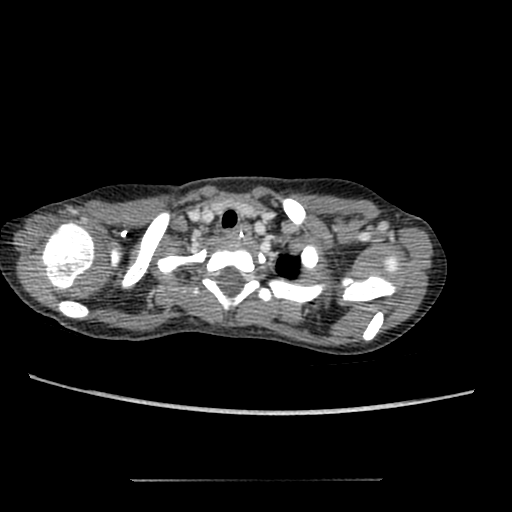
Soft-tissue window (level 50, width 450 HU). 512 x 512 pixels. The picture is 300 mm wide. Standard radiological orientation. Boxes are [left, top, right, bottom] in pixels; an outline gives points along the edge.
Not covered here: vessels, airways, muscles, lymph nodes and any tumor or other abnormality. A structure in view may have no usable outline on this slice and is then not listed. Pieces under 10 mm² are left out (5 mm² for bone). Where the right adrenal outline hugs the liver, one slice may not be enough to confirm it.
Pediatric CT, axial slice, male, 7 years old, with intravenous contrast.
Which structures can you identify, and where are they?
| Organ or tissue | Where |
|---|---|
| Vertebral canal | [216, 266, 244, 294] |
| Left lung | [276, 256, 299, 278] |
| Esophagus | [227, 222, 251, 240] |
| Bone | [42, 223, 93, 288]; [59, 301, 87, 317]; [111, 250, 118, 265]; outline 162,213 168,214 168,223 163,235 153,252 146,270 137,281 129,286 124,286 122,284 122,281 127,271 135,262 138,256 142,238 146,230 154,219; outline 203,249 206,251 206,255 202,261 186,262 176,266 166,273 162,272 158,267 157,263 162,258 165,258 170,255 184,257 191,256; outline 206,278 214,281 223,295 231,302 235,300 234,298 242,291 244,286 250,280 256,280 259,286 236,304 231,303 227,308 225,308 215,295 204,285 202,281; [207, 250, 254, 272]; [258, 252, 265, 263]; [259, 288, 271, 300]; [270, 281, 322, 302]; [283, 198, 305, 224]; [301, 246, 318, 268]; [343, 276, 394, 301]; outline 378,312 381,312 383,315 382,324 372,338 365,339 363,337 363,333 368,324; [383, 257, 398, 271] |
| Body surface (skin) | outline 221,176 335,178 368,188 424,221 435,234 446,262 445,279 437,298 407,331 392,342 370,353 341,356 266,339 196,332 142,341 82,337 34,311 1,278 1,227 19,216 105,186 180,184 |